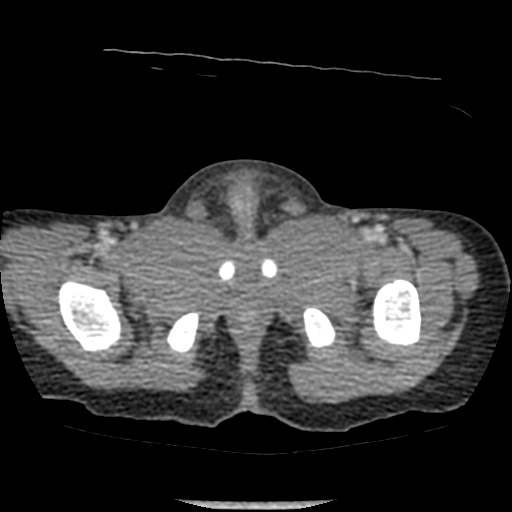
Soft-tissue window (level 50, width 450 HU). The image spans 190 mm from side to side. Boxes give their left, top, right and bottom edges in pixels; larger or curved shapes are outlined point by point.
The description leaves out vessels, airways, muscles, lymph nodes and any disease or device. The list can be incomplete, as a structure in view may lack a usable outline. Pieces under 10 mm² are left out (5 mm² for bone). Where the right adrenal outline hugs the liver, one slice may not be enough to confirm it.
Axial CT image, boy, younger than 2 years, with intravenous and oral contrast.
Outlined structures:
[{"structure": "upper right femur", "location": ["outline (65, 283) (81, 284) (105, 292) (120, 323) (119, 336) (108, 347) (87, 350) (69, 330) (64, 322) (59, 303) (60, 289)"]},
{"structure": "rectum", "location": ["left=230, top=305, right=263, bottom=338"]},
{"structure": "upper left femur", "location": ["outline (400, 279) (412, 284) (417, 291) (420, 327) (419, 337) (414, 343) (398, 344) (388, 342) (380, 337) (374, 328) (373, 303) (377, 292) (387, 283)"]},
{"structure": "remaining bones", "location": ["left=167, top=313, right=197, bottom=352", "left=219, top=261, right=234, bottom=280", "left=262, top=259, right=276, bottom=277", "left=304, top=307, right=334, bottom=347"]},
{"structure": "body surface (skin)", "location": ["outline (240, 159) (266, 161) (288, 168) (339, 204) (452, 212) (475, 221) (494, 238) (510, 260) (507, 300) (510, 307) (479, 379) (461, 403) (442, 412) (400, 415) (345, 431) (311, 432) (259, 416) (237, 417) (209, 426) (114, 418) (51, 397) (38, 387) (1, 309) (1, 304) (4, 304) (0, 278) (1, 216) (31, 208) (114, 215) (147, 212) (163, 203) (199, 170) (219, 162)"]}]